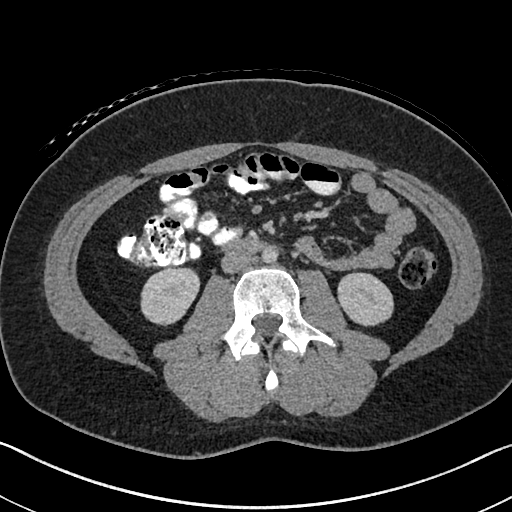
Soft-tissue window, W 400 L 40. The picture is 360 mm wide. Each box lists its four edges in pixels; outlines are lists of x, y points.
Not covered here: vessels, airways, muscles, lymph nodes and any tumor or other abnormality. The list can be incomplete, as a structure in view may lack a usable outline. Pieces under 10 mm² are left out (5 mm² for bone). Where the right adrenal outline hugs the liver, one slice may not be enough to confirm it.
Axial CT image, 13 y, boy, contrast given.
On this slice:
[{"structure": "large intestine", "location": ["outline (152, 214) (165, 214) (176, 219) (181, 224) (185, 236) (202, 248) (201, 257) (195, 261) (154, 269) (134, 265) (122, 258) (115, 247) (119, 238) (125, 233) (140, 235) (143, 231) (144, 220)", "left=398, top=246, right=438, bottom=291"]},
{"structure": "right kidney", "location": ["outline (178, 266) (189, 267) (197, 273) (200, 280) (197, 294) (189, 308) (176, 322) (169, 325) (152, 323) (144, 317) (140, 310) (142, 287) (154, 273) (165, 268)"]},
{"structure": "small intestine", "location": ["outline (251, 152) (276, 152) (293, 156) (301, 163) (312, 161) (330, 166) (341, 176) (341, 189) (333, 196) (318, 195) (298, 175) (292, 181) (266, 179) (272, 189) (242, 194) (232, 190) (219, 174) (213, 173) (209, 181) (192, 194) (199, 204) (199, 213) (210, 208) (217, 213) (222, 226) (238, 224) (243, 229) (241, 236) (225, 241) (220, 247) (204, 235) (187, 233) (176, 217) (160, 209) (160, 186) (170, 174) (221, 162) (233, 167)", "outline (355, 173) (368, 174) (379, 187) (385, 188) (400, 203) (409, 206) (415, 216) (415, 230) (406, 234) (401, 244) (390, 252) (396, 262) (391, 269) (354, 268) (344, 271) (329, 269) (313, 262) (294, 245) (298, 238) (308, 234) (315, 239) (324, 255) (334, 259) (344, 258) (368, 248) (373, 238) (384, 230) (387, 216) (384, 213) (373, 212) (365, 196) (352, 189) (350, 178)"]},
{"structure": "duodenum", "location": ["left=222, top=238, right=267, bottom=253"]},
{"structure": "spinal canal", "location": ["left=255, top=316, right=278, bottom=336"]},
{"structure": "left kidney", "location": ["left=337, top=272, right=394, bottom=326"]},
{"structure": "bones", "location": ["outline (262, 269) (280, 270) (290, 276) (299, 292) (299, 312) (302, 318) (330, 338) (334, 344) (310, 339) (303, 352) (284, 349) (283, 343) (289, 338) (279, 330) (283, 319) (280, 314) (266, 310) (257, 313) (250, 321) (254, 328) (250, 339) (257, 344) (258, 351) (253, 354) (241, 354) (237, 360) (235, 358) (224, 338) (235, 319) (233, 293) (244, 274)", "left=266, top=370, right=277, bottom=389"]},
{"structure": "skin surface", "location": ["outline (240, 77) (341, 84) (381, 96) (441, 128) (484, 167) (511, 209) (509, 388) (481, 409) (454, 423) (389, 447) (335, 451) (285, 441) (266, 441) (198, 459) (148, 455) (95, 439) (45, 415) (20, 394) (1, 355) (0, 258) (14, 217) (33, 183) (79, 131) (103, 114) (170, 86)"]}]